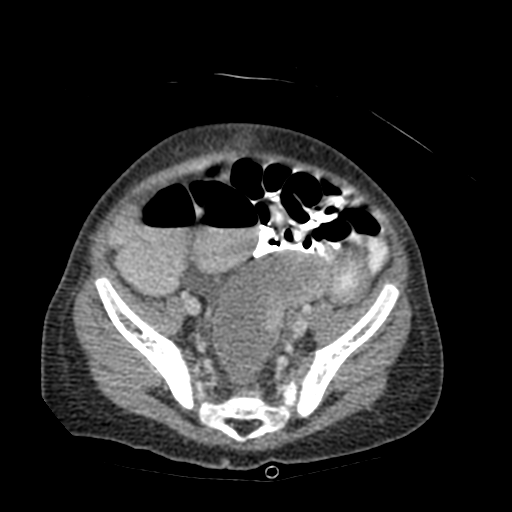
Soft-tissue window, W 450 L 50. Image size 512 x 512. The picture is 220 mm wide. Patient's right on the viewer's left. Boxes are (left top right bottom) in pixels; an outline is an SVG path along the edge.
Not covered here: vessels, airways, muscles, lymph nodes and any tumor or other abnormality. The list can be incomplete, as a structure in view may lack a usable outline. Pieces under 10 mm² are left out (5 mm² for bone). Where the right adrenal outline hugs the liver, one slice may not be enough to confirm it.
Transverse CT slice, 2-year-old boy, IV and oral contrast given.
On this slice:
Large bowel: outline M220 160L230 161L229 184L251 203L258 220L254 250L240 267L279 250L314 254L327 264L330 271L324 294L301 307L291 308L273 293L234 277L239 267L210 274L191 265L180 276L176 292L164 298L139 293L122 279L110 253L109 236L125 205L160 182Z
Rectum: outline M229 280H237L267 292L283 306L282 327L273 349L257 380L247 386L235 385L226 377L212 340L216 305L220 291Z
Small bowel: outline M240 156L284 161L320 172L341 183L376 211L390 254L364 298L352 304L332 303L326 295L331 268L317 253L280 248L254 257L261 229L258 211L254 203L230 181L232 164Z
Bone: outline M103 277L109 281L120 298L141 320L171 341L179 350L189 375L193 403L191 408L184 407L174 397L162 375L155 371L156 368L148 359L113 324L95 284L96 280Z; outline M236 397H257L273 408L284 406L289 415L280 427L256 437L248 436L264 424L263 420L255 417H223V423L234 430L241 438H244L243 440H237L220 429L210 426L201 419L200 408L203 403L216 406Z; (284 382 296 405); outline M386 284L393 285L398 291L386 318L342 362L326 386L316 407L307 415H301L297 410V404L300 399L302 382L310 370L316 351L335 341L358 322L374 304Z
Body surface (skin): outline M218 122L268 124L301 132L328 144L362 169L404 217L423 261L443 356L442 384L436 405L428 418L412 432L379 447L335 459L247 471H219L80 435L65 425L49 405L40 377L44 319L86 217L116 178L151 147L181 130Z